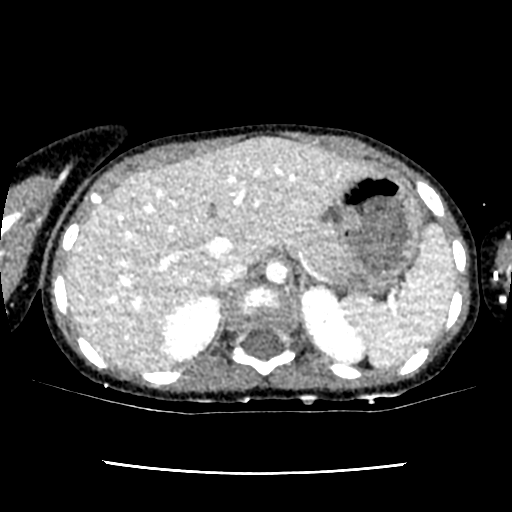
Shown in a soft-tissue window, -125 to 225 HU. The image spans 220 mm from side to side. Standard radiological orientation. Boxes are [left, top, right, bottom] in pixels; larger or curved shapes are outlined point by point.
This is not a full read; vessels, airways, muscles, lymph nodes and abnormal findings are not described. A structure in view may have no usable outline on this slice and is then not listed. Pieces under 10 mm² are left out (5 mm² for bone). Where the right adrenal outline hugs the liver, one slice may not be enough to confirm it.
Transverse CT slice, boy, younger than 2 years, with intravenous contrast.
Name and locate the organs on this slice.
| Organ or tissue | Where |
|---|---|
| Liver | outline 252,137 302,141 352,158 376,162 380,166 349,180 307,221 254,260 242,277 170,306 163,315 160,330 162,347 174,362 170,367 137,373 112,365 80,331 68,304 65,267 78,234 107,195 132,174 181,162 |
| Right kidney | outline 204,295 212,296 220,306 220,316 215,332 210,341 194,356 184,361 177,360 171,357 164,347 164,320 168,312 177,304 |
| Vertebral canal | outline 258,326 268,326 272,328 276,331 280,338 279,351 274,357 265,362 256,359 244,347 245,335 252,328 |
| Pancreas | outline 308,223 316,224 330,234 344,252 344,262 341,265 332,266 327,273 309,267 288,240 288,237 293,232 |
| Left adrenal | [299, 270, 312, 293] |
| Left kidney | outline 318,286 328,288 335,294 346,320 361,337 365,345 365,353 359,361 355,363 336,361 321,350 311,338 304,321 302,295 306,290 |
| Stomach | outline 375,170 389,171 410,187 421,211 421,232 414,255 398,280 382,288 358,289 329,279 330,270 345,264 345,252 336,238 319,224 316,213 355,177 |
| Spleen | outline 432,221 437,222 445,233 456,274 443,330 437,340 400,365 378,369 372,365 367,346 348,320 341,300 350,293 358,292 391,304 418,255 422,230 |
| Bone | [2, 214, 17, 229]; [54, 277, 66, 310]; [63, 225, 77, 249]; [79, 339, 104, 366]; [92, 194, 100, 202]; [145, 371, 178, 384]; outline 237,349 240,349 247,355 261,361 267,361 285,352 290,352 293,355 293,357 286,363 278,365 268,373 264,374 259,372 250,365 238,362 234,358 234,352; [246, 288, 272, 305]; [332, 363, 358, 378]; [401, 350, 427, 373]; [418, 183, 443, 215]; [447, 294, 461, 325]; [452, 241, 465, 269] |
| Body surface (skin) | outline 250,124 311,124 364,134 394,148 424,168 445,189 475,230 484,232 510,226 511,282 507,299 510,303 482,317 436,375 401,395 352,395 338,400 306,394 289,400 235,397 222,401 179,403 134,397 95,383 68,360 41,317 35,313 14,315 1,305 4,301 0,282 0,227 4,208 1,203 18,167 29,154 65,135 94,126 109,126 134,140 152,140 |